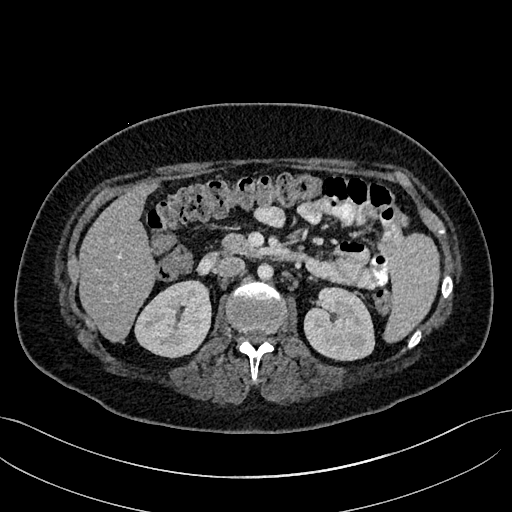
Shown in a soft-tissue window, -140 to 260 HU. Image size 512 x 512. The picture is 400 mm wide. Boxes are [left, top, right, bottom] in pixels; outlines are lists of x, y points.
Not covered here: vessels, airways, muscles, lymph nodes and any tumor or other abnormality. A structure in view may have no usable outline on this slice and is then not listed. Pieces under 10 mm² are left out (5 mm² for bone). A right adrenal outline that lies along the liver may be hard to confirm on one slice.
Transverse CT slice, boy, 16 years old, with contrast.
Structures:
Liver at outline 149,183 157,187 146,196 138,218 145,230 154,281 128,333 113,342 101,333 82,306 79,293 80,249 95,221 112,202 130,189. Right kidney at outline 184,281 196,281 206,288 210,305 209,327 201,343 192,352 180,357 158,355 144,348 138,341 135,334 136,321 160,292. Large intestine: outline 284,171 293,174 307,172 319,177 319,195 301,199 288,208 275,202 267,206 254,202 251,211 235,206 225,219 212,217 205,223 196,221 178,228 174,235 191,252 193,270 169,283 156,278 145,220 145,213 151,206 191,183 203,184 210,179 231,183 248,175 274,178; [372, 288, 390, 316]. Duodenum at outline 266,247 304,253 307,255 307,258 303,261 288,261 277,260 268,255 263,255 261,257 249,257 244,254 231,253 224,257 218,258 205,275 200,275 197,271 198,264 202,258 209,252 219,250 241,252 249,248 261,249. Pancreas at [221, 232, 249, 251]. Spinal canal: [248, 329, 266, 344]. The small intestine is at [253, 206, 285, 228]; outline 329,175 358,176 366,182 380,182 392,191 395,203 409,217 408,227 401,229 405,237 389,265 387,282 383,286 368,290 343,285 318,277 306,267 309,257 331,261 334,249 345,239 365,243 373,256 378,252 375,244 382,236 383,229 378,219 365,225 342,227 337,217 324,213 319,223 313,225 297,212 298,204 320,197 322,181. Left kidney: outline 326,287 337,287 351,292 367,309 374,336 374,347 368,355 351,360 334,359 320,353 310,344 304,332 305,316 310,308 321,306 319,293. The spleen is at outline 414,233 429,237 435,245 439,257 438,283 431,305 422,319 402,338 392,343 386,341 383,335 391,315 392,279 389,271 402,244. Skeleton: [234, 282, 279, 300]; outline 245,341 248,342 256,351 264,342 267,342 273,347 271,351 265,352 259,359 257,364 257,375 255,379 252,377 249,356 240,351 239,349 241,344; [408, 332, 419, 346]; [442, 277, 452, 297]. Outer skin contour at outline 229,102 315,104 356,112 406,134 447,169 479,221 493,278 493,307 487,337 477,356 466,367 422,395 401,401 379,413 320,429 297,433 210,433 119,417 89,397 59,383 30,360 16,329 14,293 30,229 54,185 89,150 133,124 176,110.